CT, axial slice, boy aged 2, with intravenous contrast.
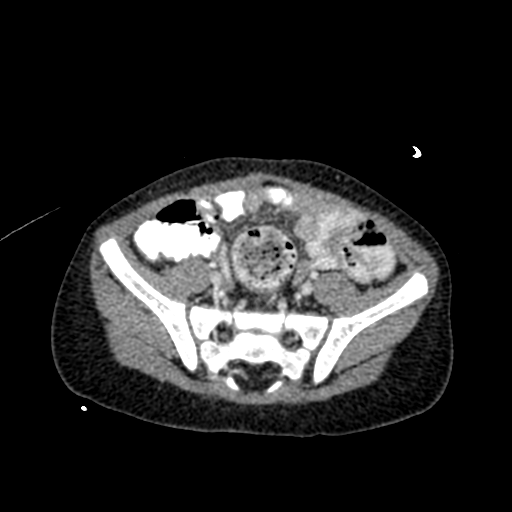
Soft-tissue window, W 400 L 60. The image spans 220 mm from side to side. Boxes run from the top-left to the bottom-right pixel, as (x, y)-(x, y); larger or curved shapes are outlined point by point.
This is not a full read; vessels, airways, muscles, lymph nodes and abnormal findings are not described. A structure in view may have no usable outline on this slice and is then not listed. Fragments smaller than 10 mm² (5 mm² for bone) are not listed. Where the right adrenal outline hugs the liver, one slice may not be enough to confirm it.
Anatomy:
[{"structure": "small bowel", "location": ["outline (265, 185) (278, 185) (327, 202) (352, 206) (370, 216) (383, 229) (395, 251) (397, 261) (393, 274) (383, 282) (361, 284) (343, 270) (314, 269) (293, 288) (291, 282) (296, 265) (307, 255) (293, 232) (297, 219) (292, 214) (265, 201) (257, 210) (220, 226) (204, 218) (197, 200) (203, 196)", "(216, 237)-(235, 291)"]},
{"structure": "large bowel", "location": ["outline (177, 198) (195, 200) (203, 219) (218, 231) (219, 241) (215, 251) (208, 260) (185, 258) (178, 262) (148, 262) (137, 251) (132, 237) (150, 214)", "outline (261, 223) (279, 228) (292, 240) (297, 249) (296, 262) (287, 281) (278, 289) (266, 294) (255, 293) (243, 287) (237, 281) (231, 264) (231, 245) (235, 237) (249, 226)"]},
{"structure": "bone", "location": ["outline (111, 238) (115, 240) (131, 267) (146, 282) (170, 300) (185, 305) (185, 318) (196, 349) (197, 363) (194, 369) (192, 370) (185, 365) (160, 319) (126, 287) (104, 259) (100, 246)", "outline (194, 306) (217, 308) (231, 314) (235, 311) (260, 314) (278, 314) (283, 311) (286, 316) (296, 314) (325, 317) (327, 327) (317, 345) (308, 351) (309, 357) (299, 377) (295, 379) (283, 373) (284, 368) (272, 360) (252, 362) (233, 358) (214, 372) (201, 356) (200, 346) (205, 340) (196, 336) (190, 322) (190, 311) with a hole (232, 318) (240, 329) (255, 327) (268, 333) (255, 335) (241, 332) (229, 344) (219, 346) (207, 339) (209, 332) (219, 321) (223, 319) (230, 323) with a hole (282, 324) (299, 333) (304, 342) (303, 348) (288, 352) (278, 343) (271, 334) (278, 332)", "(228, 379)-(236, 388)", "(270, 382)-(279, 390)", "outline (416, 272) (424, 276) (427, 282) (427, 291) (410, 303) (360, 330) (347, 343) (326, 376) (316, 382) (314, 380) (316, 358) (327, 339) (334, 319) (351, 317) (377, 305) (394, 294)"]},
{"structure": "body surface (skin)", "location": ["outline (232, 156) (305, 159) (335, 167) (389, 199) (435, 239) (450, 273) (453, 357) (447, 384) (430, 407) (390, 425) (343, 435) (290, 437) (210, 433) (157, 425) (131, 417) (93, 403) (67, 386) (54, 362) (51, 322) (62, 279) (87, 228) (111, 205) (162, 176) (198, 162)"]}]